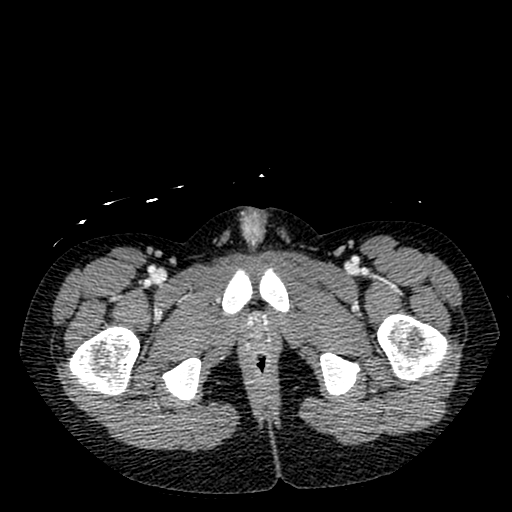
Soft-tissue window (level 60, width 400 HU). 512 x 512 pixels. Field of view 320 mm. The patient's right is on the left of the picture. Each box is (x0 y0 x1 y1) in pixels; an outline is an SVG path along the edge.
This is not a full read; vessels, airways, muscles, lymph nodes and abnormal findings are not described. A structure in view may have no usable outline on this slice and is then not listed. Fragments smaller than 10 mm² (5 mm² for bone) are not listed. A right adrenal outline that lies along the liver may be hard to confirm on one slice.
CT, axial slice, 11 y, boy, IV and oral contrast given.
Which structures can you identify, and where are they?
Upper right femur: outline M112 325H122L131 329L139 339L140 349L125 391L119 395H102L78 383L70 371L69 362L80 344Z
Prostate gland: outline M254 310H262L266 314L267 322L263 330L258 331L251 330L249 328L248 316Z
Rectum: outline M261 348H265L267 350L270 358L267 372L265 376L262 378L257 377L254 374L251 366V359L254 353Z
Upper left femur: outline M393 314L411 316L436 328L445 337L448 345L446 357L433 372L425 377L413 381H403L394 375L377 340V332L381 323Z
Remaining bones: outline M192 357L197 358L201 363L198 385L196 388L197 390L192 398L189 400H182L168 390L162 376L183 361Z; outline M238 270H242L248 277L252 293L250 298L238 311L234 313H227L222 307V299L228 284Z; outline M270 268L284 285L287 292L289 307L286 311L277 310L264 299L260 293V282L264 273Z; outline M327 352L335 354L344 360L356 363L358 365L359 370L356 373V379L353 385L345 393H341L338 395L331 394L326 388L321 369L322 367L320 365V356Z
Body surface (skin): outline M239 206L284 210L323 232L377 220L418 222L445 235L476 272L497 323L491 354L475 386L447 424L392 471L362 483L323 489H300L280 484L257 493L228 495L162 489L128 477L99 457L64 424L36 386L22 358V329L38 285L65 251L91 238L110 234L143 233L182 240L216 215Z